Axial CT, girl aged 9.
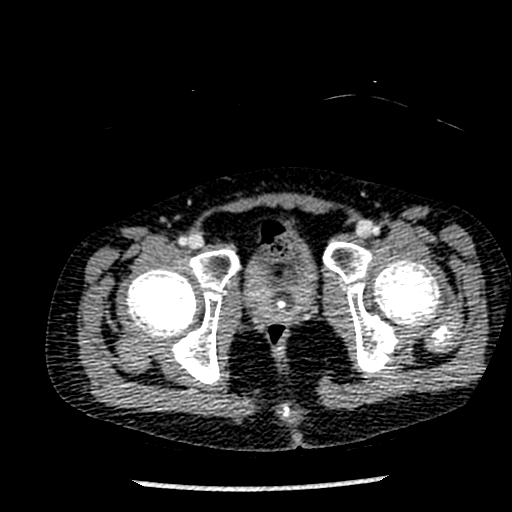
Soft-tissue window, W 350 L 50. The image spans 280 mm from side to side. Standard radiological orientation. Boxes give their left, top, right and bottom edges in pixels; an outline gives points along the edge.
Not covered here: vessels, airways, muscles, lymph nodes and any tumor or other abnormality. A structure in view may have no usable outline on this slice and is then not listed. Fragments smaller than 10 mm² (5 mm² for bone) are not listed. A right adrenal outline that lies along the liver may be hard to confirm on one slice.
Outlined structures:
| Organ or tissue | Where |
|---|---|
| Large intestine | outline (268, 216) (285, 218) (291, 223) (297, 233) (296, 250) (301, 265) (301, 272) (294, 286) (287, 284) (270, 286) (267, 269) (257, 252) (258, 224); 7.4 cm² |
| Urinary bladder | outline (276, 286) (287, 286) (291, 288) (296, 294) (297, 306) (290, 315) (273, 316) (265, 308) (266, 294) (270, 289); 2.6 cm² |
| Rectum | outline (275, 321) (283, 322) (287, 325) (287, 333) (283, 345) (283, 350) (279, 358) (273, 352) (266, 335) (267, 326) (271, 322); 1.7 cm² |
| Uterus and cervix | outline (300, 242) (304, 243) (309, 250) (316, 272) (315, 290) (309, 306) (301, 316) (291, 320) (266, 320) (255, 316) (248, 308) (244, 297) (244, 276) (250, 260) (255, 255) (261, 262) (266, 273) (267, 287) (263, 297) (263, 309) (274, 318) (287, 318) (295, 313) (299, 304) (296, 287) (303, 273) (298, 251) (298, 244); 6.8 cm² |
| Right proximal femur | outline (155, 270) (172, 272) (182, 277) (191, 288) (194, 297) (194, 309) (187, 325) (177, 334) (166, 338) (152, 337) (141, 331) (131, 320) (127, 307) (128, 290) (134, 280) (144, 273); 11.1 cm² |
| Left proximal femur | outline (398, 261) (414, 261) (421, 264) (432, 275) (437, 286) (437, 307) (429, 319) (420, 325) (405, 326) (392, 321) (378, 303) (377, 278) (387, 266); left=433, top=326, right=450, bottom=339; 10.5 cm² |
| Other bones | outline (205, 292) (219, 294) (221, 302) (215, 333) (215, 355) (220, 374) (211, 383) (204, 383) (196, 379) (177, 361) (172, 350) (174, 344) (190, 332) (201, 327) (205, 315); outline (221, 249) (229, 249) (235, 254) (239, 263) (239, 269) (228, 278) (222, 287) (222, 290) (218, 291) (211, 287) (203, 287) (201, 285) (193, 271) (193, 268) (190, 265) (190, 261) (192, 258) (200, 254); outline (336, 241) (352, 243) (369, 252) (371, 259) (368, 262) (367, 268) (362, 277) (358, 277) (346, 283) (337, 272) (330, 269) (324, 263) (323, 256) (327, 247) (332, 242); outline (358, 283) (364, 285) (361, 300) (364, 309) (371, 316) (376, 315) (382, 322) (390, 326) (397, 340) (393, 350) (386, 354) (389, 359) (384, 364) (385, 366) (373, 372) (363, 370) (357, 361) (356, 333) (353, 325) (354, 321) (349, 311) (348, 287); left=425, top=308, right=440, bottom=325 |
| Skin surface | outline (286, 166) (338, 172) (447, 202) (472, 214) (489, 230) (510, 262) (510, 299) (487, 364) (465, 401) (445, 415) (366, 441) (325, 449) (272, 453) (221, 451) (173, 443) (99, 421) (68, 404) (50, 380) (45, 342) (52, 295) (75, 248) (97, 230) (204, 182) (251, 170) |